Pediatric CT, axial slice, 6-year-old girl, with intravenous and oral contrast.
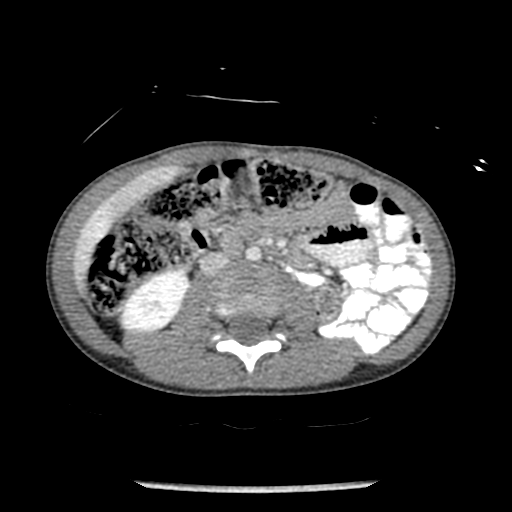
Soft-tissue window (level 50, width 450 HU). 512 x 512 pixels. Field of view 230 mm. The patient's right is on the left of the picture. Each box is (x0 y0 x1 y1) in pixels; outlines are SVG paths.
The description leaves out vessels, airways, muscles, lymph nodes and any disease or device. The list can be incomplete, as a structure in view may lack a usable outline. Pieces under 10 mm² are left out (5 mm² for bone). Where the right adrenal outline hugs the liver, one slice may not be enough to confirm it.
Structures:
Liver: outline M166 166H185L190 167V169L159 184L105 230L91 257L86 298L81 297L75 277L74 253L82 230L95 212L115 192L153 168Z
Large intestine: outline M236 157L287 161L323 172L332 179L333 190L322 203L311 209L233 210L229 221L190 264L152 276L137 286L112 315L91 313L87 305L89 266L110 228L164 184L207 164Z; outline M326 283L337 285L341 288L345 295V304L339 314L334 318L328 320L318 318L314 315L310 308V298L312 294L319 286Z
Right kidney: outline M178 272L187 278V290L174 316L163 326L152 329L134 330L125 328L121 323L122 311L134 293L163 273Z
Small intestine: outline M341 177L368 183L393 198L419 230L430 259V286L422 309L394 341L372 354L362 353L350 340L318 334L321 326L336 321L348 306V299L338 284L324 283L313 289L267 260L251 244L216 239L235 212L277 214L311 206L330 196L334 182Z
Skeleton: outline M229 339H232L248 347L265 340H277L281 346L277 351H271L262 354L255 361L253 369L249 370L247 369L244 362L234 353L228 351H219L216 348V345L219 341Z
Outer skin contour: outline M198 141L332 150L355 158L416 192L441 223L455 265L452 302L444 323L429 346L410 364L382 379L336 391L301 395H179L130 381L83 353L60 324L48 294L46 259L58 220L75 196L106 171L163 148Z